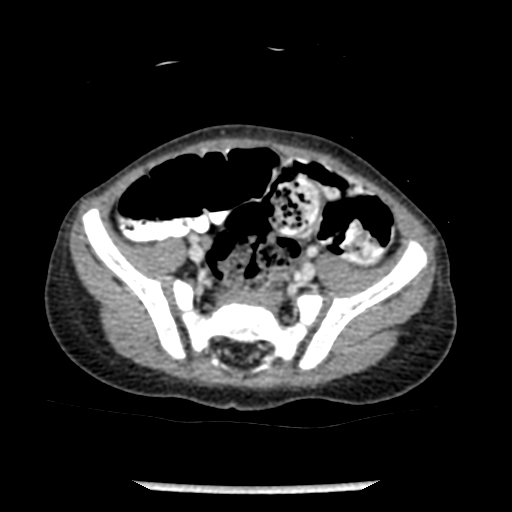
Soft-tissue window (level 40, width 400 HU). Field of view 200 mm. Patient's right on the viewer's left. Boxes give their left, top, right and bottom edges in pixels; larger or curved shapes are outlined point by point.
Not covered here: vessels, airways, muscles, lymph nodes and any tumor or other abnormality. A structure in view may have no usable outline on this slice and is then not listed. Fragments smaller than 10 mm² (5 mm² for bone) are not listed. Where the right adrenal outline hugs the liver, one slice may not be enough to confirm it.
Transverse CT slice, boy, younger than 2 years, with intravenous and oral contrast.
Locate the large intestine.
Outline (250, 145) (268, 146) (286, 156) (323, 163) (367, 185) (391, 208) (395, 218) (393, 238) (383, 256) (368, 265) (355, 265) (326, 251) (314, 240) (305, 238) (303, 253) (285, 278) (270, 284) (228, 285) (210, 273) (199, 234) (138, 242) (119, 229) (114, 216) (118, 197) (136, 176) (150, 166) (187, 151).
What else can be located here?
- Bones: outline (91, 209) (98, 211) (105, 231) (124, 258) (142, 275) (160, 283) (184, 354) (182, 358) (174, 357) (164, 348) (143, 302) (96, 253) (88, 239) (83, 221) (83, 216); outline (176, 280) (190, 286) (193, 292) (191, 310) (206, 320) (224, 305) (245, 304) (267, 310) (278, 326) (285, 330) (300, 322) (298, 298) (317, 295) (322, 300) (317, 314) (313, 321) (305, 326) (306, 332) (296, 344) (289, 359) (276, 355) (276, 346) (267, 339) (244, 340) (223, 334) (210, 336) (207, 344) (198, 351) (192, 345) (190, 333) (182, 317) (184, 311) (176, 302) (173, 290); outline (411, 241) (416, 242) (424, 251) (426, 255) (424, 266) (398, 290) (354, 316) (336, 336) (326, 355) (313, 367) (302, 368) (300, 362) (334, 299) (349, 298) (380, 281) (396, 266)
- Skin surface: outline (220, 125) (300, 131) (336, 142) (374, 167) (433, 223) (449, 259) (456, 324) (445, 357) (420, 384) (398, 397) (368, 405) (309, 400) (262, 411) (223, 410) (117, 389) (85, 372) (60, 347) (48, 323) (44, 294) (54, 242) (68, 211) (87, 192) (160, 148) (190, 133)